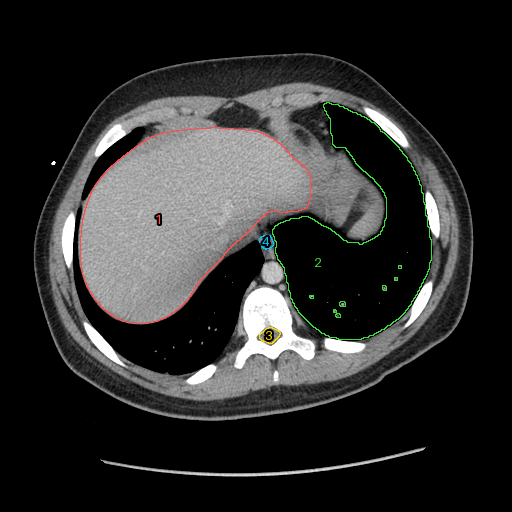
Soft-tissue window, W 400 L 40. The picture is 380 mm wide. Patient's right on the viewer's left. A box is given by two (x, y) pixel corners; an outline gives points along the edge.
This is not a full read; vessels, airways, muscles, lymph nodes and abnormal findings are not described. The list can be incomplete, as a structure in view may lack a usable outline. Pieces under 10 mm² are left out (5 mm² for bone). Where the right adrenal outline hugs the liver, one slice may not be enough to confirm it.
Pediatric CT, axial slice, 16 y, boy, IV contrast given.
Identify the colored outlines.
1: liver
2: left lung
3: vertebral canal
4: esophagus
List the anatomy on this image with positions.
Right lung: outline (246, 247) (259, 250) (259, 270) (241, 296) (233, 330) (214, 359) (185, 373) (157, 371) (131, 361) (116, 350) (88, 318) (76, 288) (74, 272) (77, 268) (87, 293) (103, 313) (130, 326) (149, 326) (178, 313) (227, 258); outline (138, 128) (141, 130) (141, 133) (135, 143) (110, 163) (101, 172) (89, 190) (86, 191) (86, 183) (88, 181) (92, 169) (99, 158) (111, 146) (125, 136) (127, 136) (133, 130)
Liver: outline (210, 127) (254, 130) (279, 142) (309, 172) (309, 203) (298, 211) (267, 212) (224, 254) (199, 281) (188, 299) (170, 315) (148, 323) (122, 321) (94, 299) (82, 274) (81, 225) (90, 193) (111, 165) (147, 138) (163, 132)
Vertebral canal: outline (268, 327) (272, 327) (280, 332) (279, 336) (272, 343) (268, 343) (259, 338) (259, 334)
Esophagus: (259, 235)-(273, 249)
Left lung: outline (326, 102) (343, 106) (374, 122) (407, 157) (421, 185) (431, 239) (429, 269) (411, 304) (390, 325) (361, 339) (329, 337) (298, 312) (290, 298) (272, 234) (278, 223) (308, 216) (344, 240) (361, 244) (379, 234) (384, 225) (384, 193) (344, 147) (332, 144) (330, 119) (323, 107)
Bone: outline (70, 214) (72, 214) (74, 217) (74, 223) (71, 260) (68, 265) (66, 263) (62, 251) (61, 237) (65, 221); outline (84, 324) (88, 324) (103, 338) (111, 347) (122, 364) (110, 359) (95, 345) (90, 339); outline (117, 124) (121, 126) (125, 133) (100, 154) (96, 155) (96, 148) (103, 137); outline (209, 365) (214, 366) (215, 370) (206, 380) (197, 384) (191, 384) (188, 381) (188, 379) (194, 374); outline (259, 288) (275, 290) (285, 300) (291, 317) (291, 330) (299, 338) (308, 340) (313, 344) (314, 355) (312, 358) (305, 359) (293, 349) (285, 349) (274, 358) (269, 358) (262, 353) (250, 354) (241, 367) (236, 367) (236, 357) (249, 339) (244, 327) (244, 304) (247, 297) with a hole (266, 318) (282, 333) (282, 336) (270, 346) (256, 338) (264, 327) (263, 323); (274, 372)-(277, 380); outline (327, 339) (340, 340) (346, 342) (357, 342) (363, 344) (363, 347) (358, 352) (339, 352) (328, 349) (326, 347) (325, 342); outline (366, 108) (373, 110) (388, 119) (403, 134) (407, 143) (405, 145) (402, 145) (395, 140) (369, 116) (366, 112); outline (428, 283) (431, 284) (431, 292) (426, 304) (418, 316) (411, 323) (406, 325) (412, 314) (412, 306) (416, 298) (422, 288); outline (428, 193) (433, 198) (438, 211) (439, 233) (437, 235) (432, 231) (428, 219) (428, 213) (426, 208) (426, 194)
Body surface (skin): outline (267, 54) (320, 54) (352, 64) (378, 82) (441, 146) (461, 180) (471, 214) (473, 254) (465, 307) (453, 330) (436, 345) (370, 387) (334, 401) (284, 413) (220, 421) (168, 417) (139, 409) (77, 375) (66, 364) (54, 343) (34, 272) (34, 240) (42, 209) (85, 123) (116, 88) (141, 74) (166, 66)